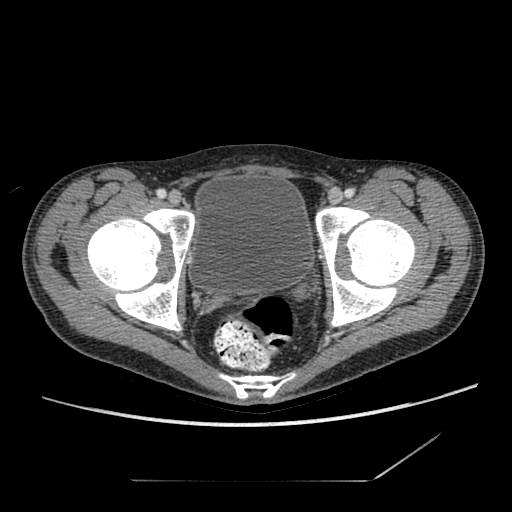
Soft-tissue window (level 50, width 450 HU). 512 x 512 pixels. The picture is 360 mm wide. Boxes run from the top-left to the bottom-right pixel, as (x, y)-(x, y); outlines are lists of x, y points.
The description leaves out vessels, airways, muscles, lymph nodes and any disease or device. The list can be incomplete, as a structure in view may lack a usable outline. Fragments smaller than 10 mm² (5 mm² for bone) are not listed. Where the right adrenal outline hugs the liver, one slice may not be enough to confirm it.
Axial CT image, male, 14 years old, IV and oral contrast given.
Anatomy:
Urinary bladder: outline (230, 175) (276, 176) (292, 183) (300, 193) (307, 213) (315, 261) (296, 283) (270, 291) (224, 293) (198, 288) (190, 281) (189, 261) (197, 225) (197, 192) (209, 180). Rectum at outline (271, 292) (284, 294) (295, 312) (295, 329) (290, 341) (277, 358) (261, 371) (245, 372) (228, 367) (219, 360) (212, 345) (218, 324) (248, 302). The right proximal femur is at outline (125, 218) (147, 225) (160, 242) (154, 260) (157, 270) (155, 275) (136, 289) (119, 289) (106, 284) (96, 276) (88, 259) (88, 245) (92, 235) (102, 226). Left proximal femur at outline (370, 220) (385, 220) (396, 224) (405, 230) (413, 240) (413, 259) (406, 272) (392, 283) (373, 285) (358, 278) (352, 271) (353, 259) (348, 240) (359, 226). Other bones: outline (162, 208) (183, 210) (194, 216) (193, 231) (184, 254) (178, 280) (176, 315) (181, 328) (179, 331) (138, 319) (125, 312) (115, 299) (117, 293) (142, 291) (155, 283) (166, 284) (173, 278) (176, 266) (170, 233) (160, 231) (143, 219) (151, 211); outline (293, 373) (295, 375) (292, 378) (285, 381) (269, 397) (265, 397) (263, 395) (267, 389) (266, 388) (257, 387) (246, 387) (244, 391) (247, 393) (247, 396) (244, 398) (238, 397) (235, 388) (228, 381) (220, 376) (220, 374) (232, 378) (242, 376) (273, 376) (278, 379) (274, 379) (269, 381) (268, 383) (275, 386) (282, 380) (288, 378) (288, 375) (291, 375); outline (332, 207) (357, 209) (369, 216) (345, 233) (338, 234) (334, 256) (336, 275) (342, 280) (355, 280) (369, 288) (393, 287) (396, 289) (394, 297) (383, 309) (370, 316) (341, 325) (333, 325) (331, 322) (334, 314) (331, 278) (316, 226) (318, 212); (344, 245)-(351, 256). Skin surface: outline (232, 144) (281, 144) (352, 160) (414, 162) (449, 177) (473, 206) (484, 245) (479, 287) (456, 329) (433, 347) (383, 369) (320, 393) (264, 408) (227, 405) (179, 391) (87, 357) (60, 339) (34, 303) (22, 264) (26, 230) (44, 194) (64, 176) (88, 166) (165, 160).